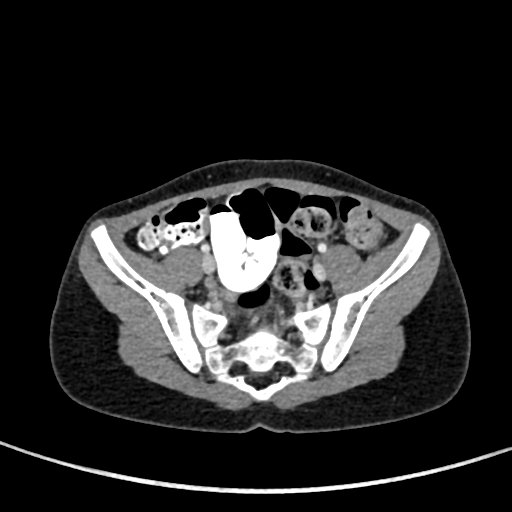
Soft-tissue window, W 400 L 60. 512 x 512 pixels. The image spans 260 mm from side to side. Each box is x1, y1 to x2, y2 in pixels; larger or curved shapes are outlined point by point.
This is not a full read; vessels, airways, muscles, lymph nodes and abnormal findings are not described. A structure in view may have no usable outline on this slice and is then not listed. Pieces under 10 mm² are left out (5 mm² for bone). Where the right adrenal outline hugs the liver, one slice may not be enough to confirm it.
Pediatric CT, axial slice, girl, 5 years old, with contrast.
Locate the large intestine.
Outline [195, 195, 202, 196, 207, 201, 209, 227, 206, 236, 200, 242, 182, 245, 160, 257, 144, 250, 136, 243, 136, 233, 152, 214, 163, 211, 184, 198]; outline [268, 185, 334, 198, 343, 194, 354, 196, 383, 221, 388, 229, 387, 235, 372, 250, 351, 245, 339, 221, 327, 235, 306, 235, 304, 238, 313, 249, 309, 266, 321, 286, 302, 297, 285, 295, 274, 289, 269, 308, 263, 313, 239, 309, 228, 302, 224, 294, 241, 293, 269, 281, 279, 261, 281, 242, 278, 225, 262, 192, 262, 188].
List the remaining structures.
Small intestine: outline [245, 187, 259, 189, 275, 221, 279, 245, 275, 263, 267, 277, 252, 287, 233, 291, 222, 284, 218, 275, 210, 236, 210, 207]
Bones: outline [101, 225, 105, 227, 119, 254, 136, 273, 166, 293, 174, 293, 182, 298, 190, 325, 190, 334, 201, 359, 197, 371, 191, 371, 181, 361, 148, 300, 121, 280, 103, 260, 91, 236, 92, 231]; outline [326, 304, 330, 314, 322, 339, 312, 346, 316, 349, 317, 357, 311, 369, 304, 373, 304, 379, 291, 381, 267, 399, 258, 399, 249, 392, 218, 379, 219, 375, 211, 370, 206, 361, 207, 348, 196, 335, 192, 315, 194, 305, 197, 305, 226, 319, 215, 339, 215, 345, 219, 347, 225, 348, 242, 342, 260, 331, 300, 347, 306, 342, 302, 331, 294, 323, 294, 316, 299, 311, 306, 312] with a hole [232, 358, 245, 361, 257, 371, 268, 369, 276, 360, 287, 360, 298, 374, 294, 378, 283, 377, 276, 384, 257, 391, 247, 385, 241, 376, 230, 378, 225, 373]; outline [417, 223, 429, 232, 417, 259, 407, 271, 372, 300, 347, 353, 334, 369, 327, 370, 321, 358, 324, 347, 330, 338, 338, 300, 342, 296, 359, 291, 374, 282, 399, 255]
Skin surface: outline [238, 159, 293, 159, 325, 164, 414, 200, 432, 213, 453, 259, 470, 323, 467, 371, 460, 388, 448, 402, 411, 421, 349, 433, 296, 435, 250, 431, 202, 435, 109, 419, 84, 408, 63, 390, 50, 359, 50, 321, 64, 266, 86, 221, 110, 204, 186, 172]